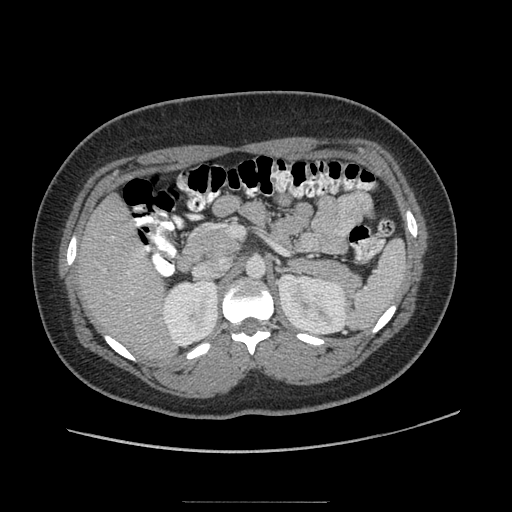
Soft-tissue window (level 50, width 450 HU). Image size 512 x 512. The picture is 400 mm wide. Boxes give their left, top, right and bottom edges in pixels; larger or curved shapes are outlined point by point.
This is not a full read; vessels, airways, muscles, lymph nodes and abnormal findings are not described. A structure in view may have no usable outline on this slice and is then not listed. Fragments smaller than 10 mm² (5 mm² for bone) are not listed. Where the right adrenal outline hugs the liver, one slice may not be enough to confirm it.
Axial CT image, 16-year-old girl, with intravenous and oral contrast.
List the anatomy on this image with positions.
The liver is at outline (112, 192) (124, 203) (141, 247) (165, 287) (159, 313) (169, 339) (177, 347) (173, 356) (150, 359) (134, 353) (100, 323) (84, 295) (78, 274) (82, 234) (94, 208); 59.3 cm². The large intestine is at outline (259, 155) (286, 161) (352, 161) (372, 172) (378, 186) (374, 191) (356, 188) (336, 194) (297, 198) (284, 191) (250, 198) (243, 189) (224, 187) (200, 212) (190, 211) (180, 201) (170, 216) (174, 226) (170, 237) (176, 251) (174, 270) (168, 276) (161, 274) (142, 244) (120, 187) (135, 177) (174, 172) (203, 163) (232, 166); outline (385, 217) (390, 218) (393, 221) (394, 227) (392, 233) (385, 240) (383, 246) (376, 255) (364, 262) (356, 261) (354, 259) (353, 248) (348, 239) (350, 230) (355, 226) (362, 224) (369, 227) (374, 232) (381, 219); 73.7 cm². The right kidney is at outline (181, 282) (210, 282) (215, 286) (217, 296) (217, 315) (213, 329) (198, 341) (183, 346) (176, 344) (172, 339) (162, 313) (167, 293); 17.8 cm². Small intestine: left=173, top=215, right=185, bottom=230; left=183, top=213, right=204, bottom=221; outline (354, 191) (364, 191) (371, 196) (375, 216) (363, 219) (348, 230) (345, 238) (348, 246) (344, 254) (313, 251) (292, 253) (271, 237) (267, 224) (260, 227) (237, 211) (219, 217) (212, 210) (219, 197) (232, 194) (243, 203) (261, 201) (277, 220) (290, 214) (297, 202) (306, 202) (315, 209) (323, 196) (337, 197); left=273, top=194, right=292, bottom=206; 37.0 cm². Duodenum: left=176, top=250, right=198, bottom=272; 2.0 cm². Pancreas: left=188, top=229, right=240, bottom=255; outline (297, 258) (329, 260) (338, 262) (356, 273) (360, 279) (360, 283) (355, 289) (347, 291) (335, 279) (311, 275) (300, 271) (288, 264) (289, 260); 13.7 cm². The right adrenal gland is at left=193, top=277, right=212, bottom=280. Spinal canal: left=240, top=318, right=259, bottom=334. Left adrenal gland at left=274, top=265, right=300, bottom=273. Left kidney at outline (283, 274) (326, 280) (338, 284) (343, 291) (345, 312) (342, 329) (318, 334) (292, 324) (284, 314) (278, 292) (278, 281); 19.9 cm². Spleen: outline (394, 238) (400, 238) (405, 249) (406, 265) (401, 285) (393, 300) (372, 324) (361, 330) (350, 329) (346, 323) (346, 316) (354, 307) (354, 294) (366, 283) (375, 270) (384, 247); 17.4 cm². The bones are at left=67, top=239, right=75, bottom=263; outline (108, 336) (121, 344) (133, 357) (131, 359) (118, 353) (107, 342) (106, 338); outline (201, 344) (207, 344) (209, 346) (207, 351) (201, 355) (190, 359) (188, 357) (188, 354); left=222, top=291, right=273, bottom=323; outline (258, 331) (268, 332) (269, 334) (266, 338) (260, 340) (256, 344) (252, 353) (248, 350) (247, 346) (243, 342) (236, 341) (232, 338) (233, 334) (243, 333) (248, 336) (251, 336); left=298, top=334, right=322, bottom=345; outline (391, 307) (395, 309) (391, 317) (384, 325) (376, 331) (374, 331) (374, 327) (380, 317); left=406, top=213, right=417, bottom=235. Skin surface at outline (258, 90) (317, 92) (358, 102) (390, 120) (425, 155) (449, 199) (457, 236) (453, 288) (439, 325) (420, 355) (393, 381) (354, 401) (308, 413) (187, 419) (122, 403) (96, 391) (60, 359) (46, 334) (38, 310) (32, 277) (32, 239) (38, 210) (48, 186) (69, 154) (85, 137) (121, 114) (178, 98).